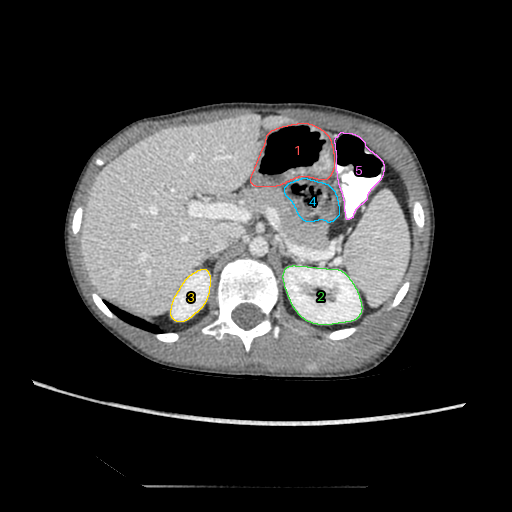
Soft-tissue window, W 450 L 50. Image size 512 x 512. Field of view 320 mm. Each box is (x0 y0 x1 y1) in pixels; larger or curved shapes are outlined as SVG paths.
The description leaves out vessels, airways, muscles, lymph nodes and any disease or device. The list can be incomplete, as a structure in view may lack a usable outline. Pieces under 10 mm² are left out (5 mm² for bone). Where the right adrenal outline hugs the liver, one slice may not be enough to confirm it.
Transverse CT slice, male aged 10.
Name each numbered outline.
1: stomach
2: left kidney
3: right kidney
4: small bowel
5: large bowel
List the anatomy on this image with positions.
Liver: outline M243 113H254L262 118L284 116L294 121L268 128L263 126L259 130L261 143L257 155L247 178L236 188L224 193L201 192L188 200L186 211L189 216L215 220L208 234L209 253L180 282L167 308L154 315H144L103 296L88 274L81 245L86 203L102 169L161 130L214 122Z
Right lung: outline M114 307L118 310H121L150 324L155 327L156 330L143 329L141 327L125 321L113 311L112 308Z
Right kidney: (170 269 210 321)
Vertebral canal: (233 303 262 330)
Pancreas: outline M278 188L282 189L284 198L300 221L311 224L323 222L327 225L326 247L313 248L293 243L288 238L280 215L273 206L266 205L261 210L256 209L249 206L242 195V190L245 189Z
Stomach: outline M297 123L312 124L329 136L334 153V168L331 175L327 179L299 176L276 186L253 185L250 177L266 135L276 128Z
Left kidney: outline M292 265L338 269L344 272L359 294L362 306L359 316L351 321L332 324L312 323L301 317L290 302L282 278L284 269Z
Small bowel: (284 178 339 222)
Large bowel: outline M340 132L359 136L384 164L381 179L370 190L367 199L355 210L353 217L349 219L345 217L344 201L336 171L334 139Z
Spleen: outline M385 188L392 193L401 209L409 232L410 250L407 266L398 285L381 305L372 307L344 264V247L372 199Z
Bone: (72 208 82 233); (92 294 112 317); (96 160 102 164); (157 333 178 342); outline M239 259H250L267 266L273 274L277 288V298L267 314L256 304L247 301L239 303L231 311L230 316L233 322L245 331L263 321L269 322L270 329L263 335L254 337L247 350L239 336L226 332L220 339H217L202 331L219 317L218 287L223 269L229 263Z; (274 328 278 336); (329 328 355 340); (392 282 409 306); (413 202 424 227)
Body surface (skin): outline M226 102H296L350 110L387 125L414 152L425 176L433 207L434 230L429 266L403 334L390 353L372 369L343 379L315 381L257 375L222 377L177 371L132 350L90 311L79 294L66 258L64 229L74 188L91 156L116 133L138 120Z